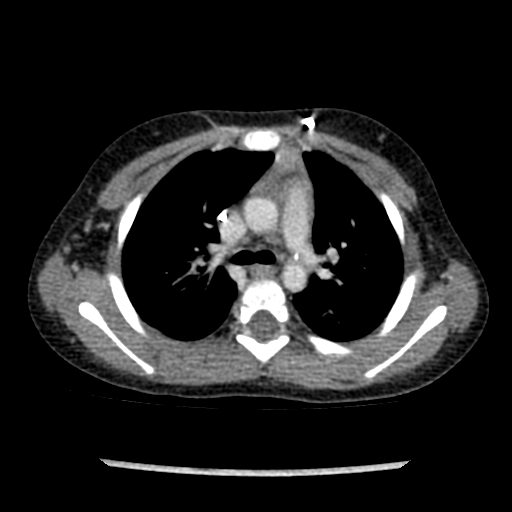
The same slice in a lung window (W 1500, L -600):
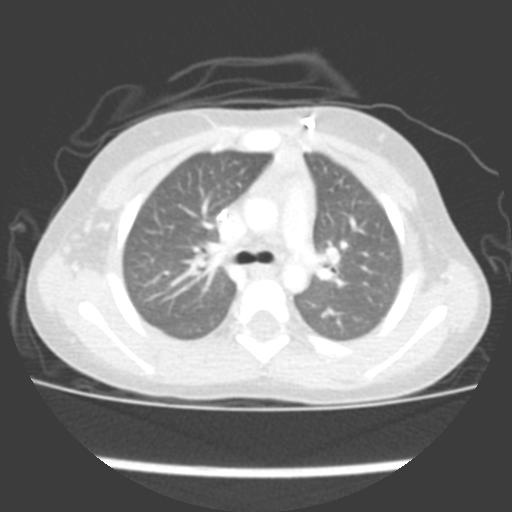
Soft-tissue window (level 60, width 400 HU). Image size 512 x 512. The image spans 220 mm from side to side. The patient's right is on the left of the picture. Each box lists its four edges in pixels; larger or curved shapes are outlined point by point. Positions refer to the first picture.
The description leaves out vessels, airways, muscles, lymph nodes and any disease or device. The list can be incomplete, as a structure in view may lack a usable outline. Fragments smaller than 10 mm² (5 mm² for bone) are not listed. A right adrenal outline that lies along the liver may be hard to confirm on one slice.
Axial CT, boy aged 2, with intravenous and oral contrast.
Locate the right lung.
Outline (224, 150) (268, 152) (272, 158) (249, 187) (223, 207) (212, 221) (206, 219) (208, 200) (205, 199) (201, 205) (201, 225) (214, 230) (216, 239) (194, 245) (193, 257) (185, 261) (189, 266) (170, 285) (174, 286) (189, 276) (193, 278) (188, 284) (191, 285) (206, 276) (205, 291) (220, 268) (235, 284) (235, 294) (227, 313) (215, 328) (195, 339) (180, 339) (152, 325) (138, 312) (124, 280) (124, 247) (143, 204) (179, 164) (199, 152) (213, 154); 28.1 cm².
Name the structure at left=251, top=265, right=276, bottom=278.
Esophagus.
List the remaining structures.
Spinal canal: left=250, top=311, right=277, bottom=343
Thymus: outline (285, 148) (294, 148) (299, 153) (305, 170) (306, 184) (298, 179) (292, 179) (287, 185) (280, 200) (276, 199) (267, 192) (256, 193) (257, 187) (263, 182) (270, 172) (277, 151) (279, 149); 2.7 cm²
Left lung: outline (313, 152) (323, 154) (347, 169) (370, 192) (383, 209) (401, 254) (401, 278) (389, 308) (373, 328) (351, 339) (331, 339) (321, 335) (304, 320) (294, 302) (295, 296) (309, 286) (313, 277) (339, 287) (345, 283) (339, 277) (340, 252) (348, 247) (348, 243) (341, 239) (338, 248) (329, 240) (324, 249) (318, 250) (312, 237) (316, 188) (305, 156); 22.2 cm²
Bones: outline (82, 302) (90, 303) (98, 311) (112, 333) (135, 356) (149, 365) (153, 369) (153, 371) (151, 373) (148, 373) (134, 359) (117, 345) (100, 327) (84, 317) (79, 311) (79, 305); outline (110, 275) (114, 275) (120, 281) (125, 294) (137, 316) (138, 322) (143, 331) (142, 333) (134, 329) (129, 324) (117, 306) (110, 285); left=119, top=196, right=140, bottom=244; outline (238, 335) (246, 335) (254, 339) (258, 343) (264, 344) (272, 340) (275, 340) (282, 335) (285, 335) (288, 338) (288, 340) (274, 354) (265, 361) (262, 361) (237, 340) (236, 337); left=239, top=281, right=287, bottom=323; left=244, top=131, right=279, bottom=149; left=310, top=337, right=349, bottom=354; outline (438, 306) (444, 306) (446, 308) (445, 315) (440, 322) (424, 333) (400, 356) (382, 368) (373, 376) (367, 377) (365, 375) (368, 371) (383, 363) (398, 352) (410, 340) (428, 316); left=381, top=194, right=403, bottom=240; outline (411, 275) (415, 277) (415, 282) (410, 301) (403, 315) (396, 324) (385, 334) (381, 335) (386, 319) (405, 281)
Skin surface: outline (300, 108) (340, 108) (368, 116) (400, 136) (425, 165) (449, 219) (481, 273) (488, 297) (487, 316) (479, 337) (450, 370) (416, 391) (363, 403) (299, 403) (253, 398) (198, 400) (147, 395) (110, 385) (74, 367) (50, 347) (36, 328) (28, 306) (32, 263) (51, 223) (89, 167) (109, 144) (144, 121) (175, 112)